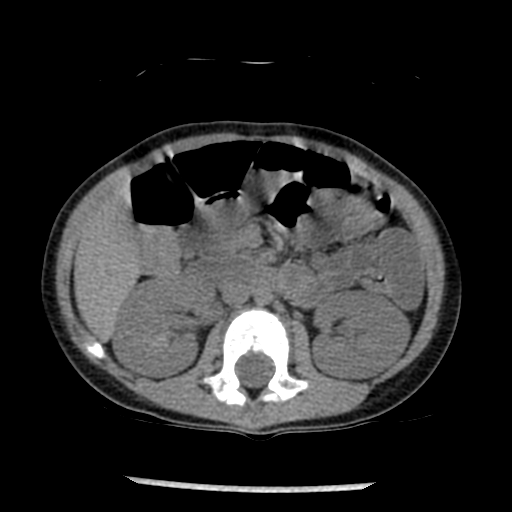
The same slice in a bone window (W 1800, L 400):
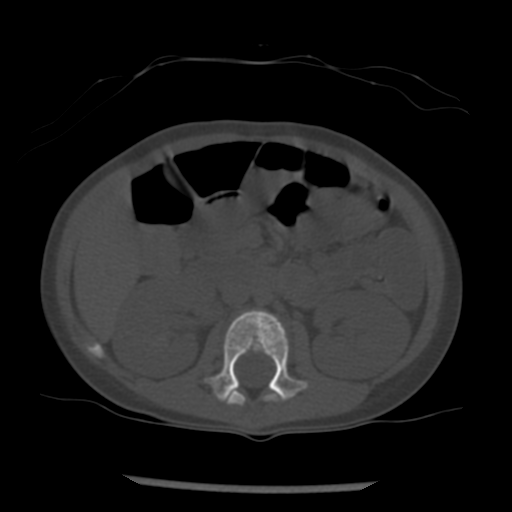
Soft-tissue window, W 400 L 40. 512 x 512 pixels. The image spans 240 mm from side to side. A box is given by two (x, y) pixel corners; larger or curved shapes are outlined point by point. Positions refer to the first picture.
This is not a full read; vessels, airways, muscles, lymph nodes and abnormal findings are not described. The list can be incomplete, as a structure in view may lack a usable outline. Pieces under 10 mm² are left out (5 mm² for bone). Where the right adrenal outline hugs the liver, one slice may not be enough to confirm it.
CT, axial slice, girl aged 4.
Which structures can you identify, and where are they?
Liver: outline (124, 180) (136, 272) (117, 307) (109, 338) (101, 342) (91, 331) (78, 300) (75, 257) (92, 211) (109, 191)
Duodenum: (188, 256)-(277, 286)
Small intestine: outline (270, 140) (302, 144) (340, 158) (353, 167) (357, 177) (369, 176) (387, 190) (394, 200) (389, 221) (414, 235) (422, 257) (424, 292) (415, 310) (405, 309) (394, 301) (386, 272) (375, 264) (363, 267) (352, 285) (322, 295) (311, 308) (289, 302) (279, 288) (280, 267) (285, 262) (306, 260) (309, 253) (302, 242) (267, 214) (257, 218) (264, 238) (259, 247) (216, 254) (184, 253) (178, 230) (195, 219) (197, 207) (202, 202) (238, 191)
Large intestine: outline (238, 140) (263, 141) (239, 186) (198, 202) (193, 216) (185, 223) (154, 226) (174, 231) (180, 246) (181, 268) (161, 274) (138, 273) (132, 232) (135, 220) (129, 205) (130, 180) (178, 152) (205, 144); (358, 267)-(389, 295)
Right kidney: outline (172, 274) (205, 276) (215, 285) (216, 294) (209, 309) (201, 315) (175, 312) (168, 316) (174, 327) (198, 335) (197, 355) (182, 371) (153, 378) (128, 368) (117, 359) (112, 336) (118, 309) (132, 288) (148, 278)
Left kidney: outline (347, 289) (365, 289) (385, 297) (404, 313) (410, 324) (409, 339) (401, 357) (369, 378) (328, 376) (318, 368) (313, 357) (312, 345) (318, 334) (313, 322) (316, 306) (323, 297)
Skeleton: (88, 343)-(102, 356); outline (252, 310) (265, 311) (280, 322) (288, 346) (287, 374) (307, 385) (283, 400) (279, 396) (276, 400) (264, 399) (266, 395) (274, 393) (268, 384) (275, 373) (275, 364) (261, 349) (255, 350) (250, 346) (234, 364) (234, 373) (239, 383) (236, 389) (245, 400) (242, 404) (230, 404) (217, 397) (213, 386) (206, 379) (214, 377) (223, 368) (224, 341) (231, 323) (244, 312)
Outer skin contour: outline (194, 122) (281, 122) (331, 130) (376, 152) (414, 182) (431, 201) (445, 223) (457, 253) (461, 303) (455, 330) (441, 360) (425, 382) (402, 403) (360, 425) (331, 431) (242, 435) (190, 429) (113, 403) (87, 383) (66, 358) (50, 328) (42, 303) (44, 252) (60, 209) (85, 179) (125, 150) (153, 134)